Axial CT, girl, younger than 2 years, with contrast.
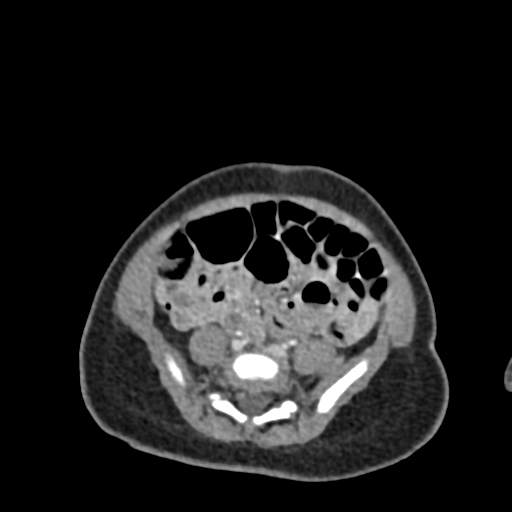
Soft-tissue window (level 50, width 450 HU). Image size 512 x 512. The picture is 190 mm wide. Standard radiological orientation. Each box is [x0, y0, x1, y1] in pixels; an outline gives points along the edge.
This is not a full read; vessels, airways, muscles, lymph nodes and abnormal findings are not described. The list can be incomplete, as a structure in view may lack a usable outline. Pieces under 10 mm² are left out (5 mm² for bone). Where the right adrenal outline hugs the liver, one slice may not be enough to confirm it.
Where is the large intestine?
Outline 266,199 276,200 277,235 290,265 288,276 273,289 280,314 290,324 312,329 338,321 351,337 350,345 335,346 324,340 301,340 293,335 272,338 266,329 262,310 263,285 237,263 207,269 207,284 194,301 197,323 192,328 177,331 157,303 153,289 155,264 162,248 178,227 183,229 190,220.
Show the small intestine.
Outline 236,264 262,287 259,305 267,335 262,344 251,344 236,339 216,321 198,325 199,312 196,301 210,282 210,272; outline 279,198 303,204 352,228 369,239 381,254 388,291 379,320 361,339 354,340 338,319 310,327 289,321 280,311 275,289 290,277 292,263 279,236.
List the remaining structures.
- Bones: [168, 359, 182, 382]; [210, 394, 246, 422]; [233, 354, 277, 379]; [253, 401, 296, 424]; outline 363,360 365,360 366,362 365,371 339,395 333,405 326,412 318,411 318,404 320,402 320,398 322,395 339,379
- Skin surface: outline 240,162 309,164 346,176 379,202 415,256 433,300 437,344 447,378 447,405 433,435 400,461 370,473 333,481 290,481 208,469 135,449 105,431 88,410 80,387 80,342 92,299 114,255 134,228 179,187 205,172